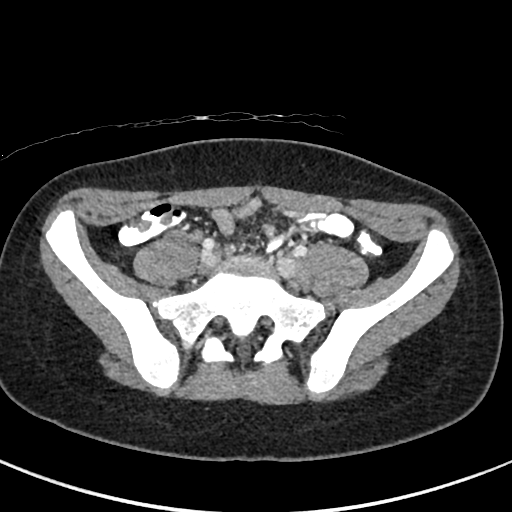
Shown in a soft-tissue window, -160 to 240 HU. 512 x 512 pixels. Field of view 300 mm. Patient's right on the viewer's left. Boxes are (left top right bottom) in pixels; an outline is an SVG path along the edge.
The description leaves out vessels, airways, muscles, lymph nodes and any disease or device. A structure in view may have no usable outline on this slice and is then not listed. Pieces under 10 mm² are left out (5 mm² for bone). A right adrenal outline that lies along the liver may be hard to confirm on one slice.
Axial CT, girl, 12 years old, with contrast.
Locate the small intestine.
Outline M256 194L261 200V205L249 215L239 219L235 223V231L233 233L229 235L223 234L210 216L209 211L213 208H229L236 206Z; outline M282 210L312 213H338L348 217L355 227L352 233L344 239L319 230L299 232L289 237L272 252L266 253L265 246L268 238L263 233L261 224L264 222L272 224L275 227L276 232L280 234L294 223L293 218L287 217L281 213Z.
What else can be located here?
Large intestine: outline M161 202H169L184 207L188 211L189 217L181 224L147 241L130 247L122 244L117 236L120 227L144 210Z; (354 228 383 259)
Skeleton: outline M67 210L73 214L84 257L98 277L116 293L140 299L146 305L157 330L175 347L178 357L177 375L168 387L153 385L142 376L134 364L130 342L121 323L52 249L46 233L58 215Z; outline M220 272L272 279L290 295L321 304L325 315L300 341L285 339L281 343V355L268 363L254 359L274 332L275 323L266 314L260 315L245 335L234 333L224 315H215L189 343L183 339L174 321L162 317L153 303L195 291Z; (202 338 232 361); outline M432 230L441 232L448 241L453 257L447 267L413 297L378 320L359 337L341 377L331 388L320 392L312 391L307 385L312 368L311 358L326 340L339 315L345 309L376 304L401 287L418 264Z
Outer skin contour: outline M209 138H283L337 148L440 190L468 214L485 240L495 264L503 305V336L497 368L486 394L470 413L453 425L420 439L348 457L317 461H197L133 451L77 435L32 415L1 392V243L27 201L48 181L77 166Z